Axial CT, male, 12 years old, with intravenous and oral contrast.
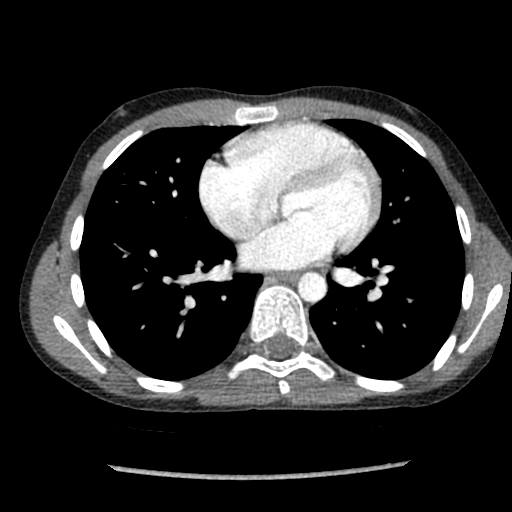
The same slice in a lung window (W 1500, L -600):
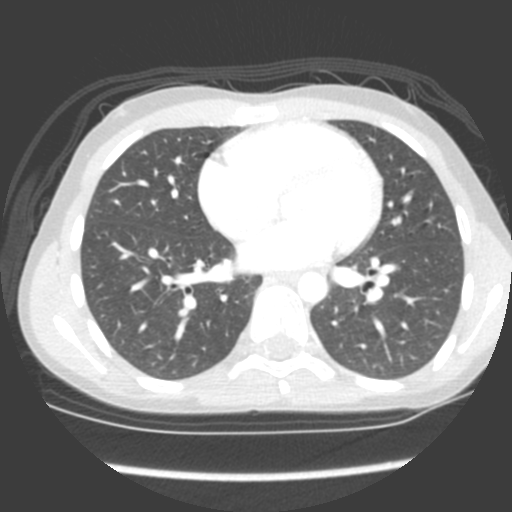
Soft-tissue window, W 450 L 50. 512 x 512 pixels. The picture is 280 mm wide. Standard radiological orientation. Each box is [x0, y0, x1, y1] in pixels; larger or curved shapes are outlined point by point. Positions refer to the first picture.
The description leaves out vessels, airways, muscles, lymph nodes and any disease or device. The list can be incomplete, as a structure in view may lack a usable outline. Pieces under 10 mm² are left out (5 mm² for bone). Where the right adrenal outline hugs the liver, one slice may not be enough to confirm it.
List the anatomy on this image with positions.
[{"structure": "right lung", "location": ["outline 195,126 233,126 239,129 203,162 197,180 201,209 210,225 232,244 234,255 206,270 198,259 192,271 163,275 161,281 183,289 202,282 229,282 239,274 258,274 261,283 253,295 245,327 222,360 189,377 161,379 132,365 107,340 86,301 80,247 94,190 116,160 131,145 156,130 with a hole 151,247 158,252 157,258 149,255 with a hole 186,293 196,299 196,307 186,316 184,330 177,338 175,333 183,318 178,312"]},
{"structure": "heart", "location": ["outline 288,121 314,123 344,136 363,152 378,180 377,213 368,233 349,251 320,265 280,268 261,263 211,221 200,198 200,176 212,154 253,128"]},
{"structure": "spinal canal", "location": ["[266, 336, 292, 358]"]},
{"structure": "esophagus", "location": ["[276, 271, 294, 281]"]},
{"structure": "left lung", "location": ["outline 334,120 357,120 381,128 419,155 432,168 451,202 461,240 463,280 459,308 451,328 424,365 393,379 370,377 340,364 325,349 310,320 310,311 327,296 334,284 354,288 370,283 365,301 373,304 384,294 383,288 390,281 389,274 397,267 393,263 381,264 375,256 369,260 371,274 359,272 355,265 340,263 374,231 382,213 383,180 367,152 353,137 333,125 with a hole 375,319 384,327 383,335 375,327"]},
{"structure": "bones", "location": ["outline 54,316 59,316 69,325 85,350 105,369 103,373 94,366 79,348 66,339 59,332 53,321", "[70, 216, 83, 249]", "[70, 274, 83, 306]", "outline 89,320 92,321 101,332 109,348 109,355 107,355 98,346 90,334 88,328", "outline 139,130 141,131 141,134 133,140 108,166 105,168 103,167 103,163 111,151 123,139", "[137, 377, 182, 392]", "outline 301,352 309,354 313,358 321,361 333,372 332,376 326,379 322,379 306,367 299,367 281,377 275,376 268,371 254,367 240,370 234,377 231,377 229,375 238,363 254,354 268,361 283,362 297,357", "[235, 106, 277, 124]", "[251, 286, 307, 345]", "[279, 380, 289, 393]", "[357, 377, 401, 392]", "outline 384,123 391,124 403,130 411,136 421,146 425,155 420,154 402,138 385,127 383,125", "outline 451,336 455,337 454,346 444,363 438,369 435,370 434,360 438,352", "[456, 207, 470, 242]", "outline 497,284 499,284 502,287 502,294 499,301 482,321 477,332 468,346 462,352 460,352 458,348 467,341 480,322 486,308 487,297 494,286", "[462, 274, 473, 309]"]},
{"structure": "skin surface", "location": ["outline 321,85 349,86 387,94 428,116 460,151 510,231 510,301 491,354 476,376 445,401 427,407 174,413 137,410 109,403 50,370 35,354 24,334 19,312 20,286 32,246 86,137 122,104 161,90 204,87 266,94"]}]